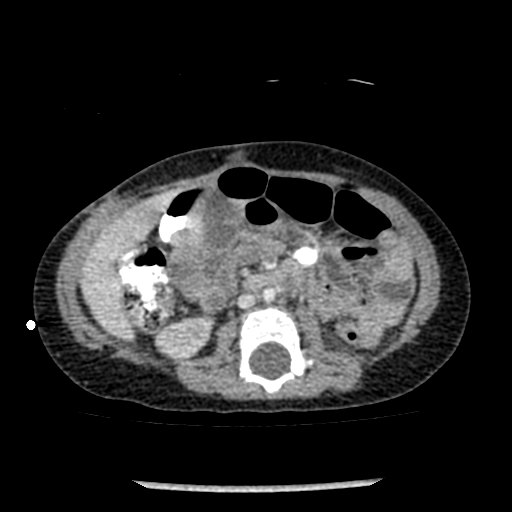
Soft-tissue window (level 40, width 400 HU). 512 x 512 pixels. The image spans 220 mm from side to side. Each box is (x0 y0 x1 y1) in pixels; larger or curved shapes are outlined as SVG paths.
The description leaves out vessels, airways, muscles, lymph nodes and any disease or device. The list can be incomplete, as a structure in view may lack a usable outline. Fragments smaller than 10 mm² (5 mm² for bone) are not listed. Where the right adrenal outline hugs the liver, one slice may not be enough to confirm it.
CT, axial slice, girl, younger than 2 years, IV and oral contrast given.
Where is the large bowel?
Outline M151 230L157 234L168 253L174 311L167 323L156 333H142L132 327L120 307L123 284L117 266L118 259Z; outline M346 322L354 323L357 329L362 334L367 336L378 337L381 340L379 345L372 350H360L345 341L338 334V331L341 325Z.
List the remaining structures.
- Liver: outline M172 188L177 191L151 227L116 259V272L121 283L117 305L134 334L132 340L124 341L108 333L99 324L84 300L81 292L84 259L100 234L118 216L136 204Z
- Right kidney: (155 314 213 361)
- Small bowel: outline M236 164H250L270 173L303 176L346 186L385 210L403 232L414 261L417 285L403 321L382 336L362 332L352 319L324 323L301 301L279 296L271 286L254 292H240L214 313H206L196 302L190 303L182 297L174 286L170 252L159 235L157 223L173 198L184 188L199 185Z
- Bone: outline M268 308L283 312L293 322L301 355L306 362L311 360L310 364L305 365L300 375L294 374L292 379L286 380L277 390L272 392L267 391L260 383L246 381L240 375L242 359L240 341L244 322L252 312Z with a hole M268 340L281 343L287 348L291 356V371L276 380H267L252 374L248 365L251 351L261 342Z
- Body surface (skin): outline M276 140L322 144L367 160L408 186L443 221L461 251L470 287L466 324L446 362L419 386L388 401L351 409L298 413L162 411L95 395L70 379L46 350L32 317L36 271L57 232L98 197L164 158L211 146Z